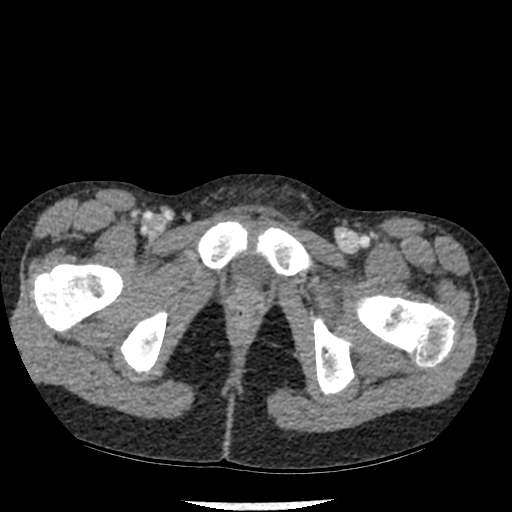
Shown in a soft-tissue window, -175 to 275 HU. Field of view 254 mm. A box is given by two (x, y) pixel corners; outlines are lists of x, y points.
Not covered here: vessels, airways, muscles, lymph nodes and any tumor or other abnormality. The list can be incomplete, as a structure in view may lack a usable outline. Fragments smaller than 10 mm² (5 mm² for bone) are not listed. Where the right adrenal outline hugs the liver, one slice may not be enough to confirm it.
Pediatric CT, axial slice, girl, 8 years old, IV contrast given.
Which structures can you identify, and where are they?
| Structure | Location |
|---|---|
| Right proximal femur | outline (60, 264) (109, 267) (120, 276) (122, 287) (109, 304) (72, 326) (56, 331) (46, 324) (38, 310) (34, 283) (39, 274) (45, 274) |
| Urinary bladder | (230, 253)-(269, 287) |
| Rectum | (231, 310)-(255, 345) |
| Left proximal femur | outline (376, 295) (428, 303) (448, 315) (455, 323) (455, 333) (447, 355) (432, 367) (420, 367) (406, 351) (373, 333) (358, 318) (356, 306) (361, 298) |
| Other bones | (121, 312)-(166, 371); (198, 221)-(247, 268); (257, 228)-(309, 275); (313, 318)-(354, 393) |
| Skin surface | outline (235, 174) (271, 174) (292, 178) (351, 208) (400, 210) (436, 216) (468, 231) (492, 256) (510, 289) (493, 349) (467, 398) (430, 440) (381, 459) (321, 469) (262, 469) (231, 463) (165, 461) (92, 445) (73, 433) (48, 404) (22, 359) (1, 300) (1, 227) (31, 200) (64, 184) (118, 181) (156, 192) (176, 193) |